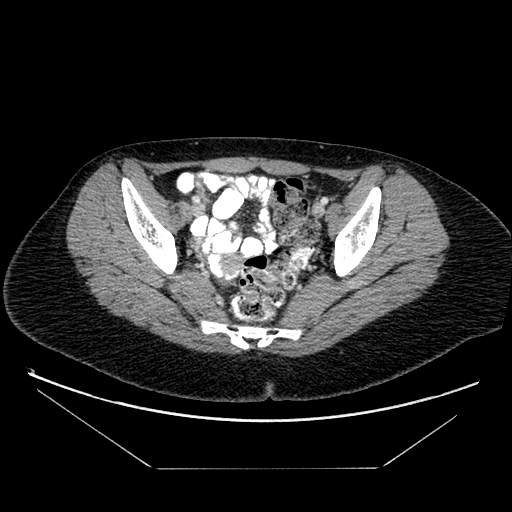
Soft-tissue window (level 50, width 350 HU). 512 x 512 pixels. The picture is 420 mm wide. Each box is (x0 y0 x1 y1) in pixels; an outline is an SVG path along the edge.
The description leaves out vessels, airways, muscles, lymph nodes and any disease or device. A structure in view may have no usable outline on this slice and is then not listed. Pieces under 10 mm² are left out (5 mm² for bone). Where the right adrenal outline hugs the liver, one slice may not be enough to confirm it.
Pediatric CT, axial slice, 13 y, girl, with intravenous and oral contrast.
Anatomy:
Small bowel at outline M201 171L224 175L257 174L274 179L267 202L277 246L270 253L248 256L233 250L222 252L218 266L222 272L234 275L229 283L220 282L210 273L196 251L190 234L191 223L201 215L212 213L214 201L226 187L223 185L213 192L199 190L195 178Z. Large bowel at (176 171 193 195); outline M285 177L302 178L316 185L309 196V203L311 214L321 226V233L306 268L297 274L295 286L285 293L284 302L277 307L260 293L240 291L238 278L247 259L263 254L273 261L285 249L280 244L269 205L273 184Z. Rectum: (230 292 274 323). Uterus with cervix: (220 253 243 273). Bone: outline M124 178L131 182L151 214L174 238L177 261L173 271L169 274L153 262L131 230L121 189Z; outline M203 321L223 324L233 332H237L240 327L249 326L264 328L266 330L267 335H275L281 329L299 330L300 333L296 339L291 337L277 336L267 345L261 347L258 346V342L261 339L260 337L254 338L242 336V339L248 345V347L244 349L232 343L231 338L225 332L216 331L205 333L202 330Z; outline M375 187L381 192V198L378 225L373 243L359 263L345 275L340 276L336 273L334 266L335 239L362 206L371 189Z. Body surface (skin) at outline M220 136L294 138L378 150L429 168L467 190L510 231V290L499 326L413 371L362 391L315 401L265 400L256 403L191 401L147 391L53 351L14 326L1 291L8 264L30 227L84 164L103 152L126 144Z.